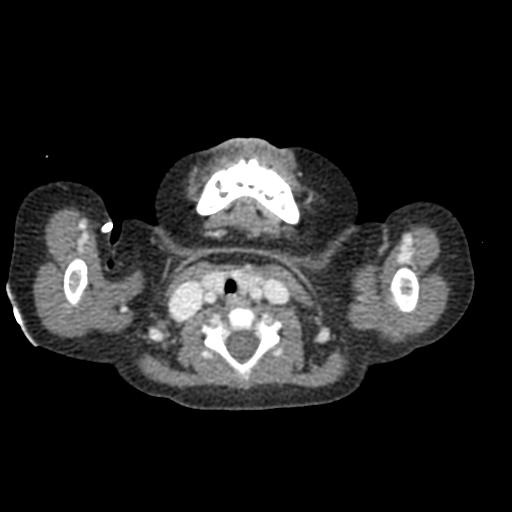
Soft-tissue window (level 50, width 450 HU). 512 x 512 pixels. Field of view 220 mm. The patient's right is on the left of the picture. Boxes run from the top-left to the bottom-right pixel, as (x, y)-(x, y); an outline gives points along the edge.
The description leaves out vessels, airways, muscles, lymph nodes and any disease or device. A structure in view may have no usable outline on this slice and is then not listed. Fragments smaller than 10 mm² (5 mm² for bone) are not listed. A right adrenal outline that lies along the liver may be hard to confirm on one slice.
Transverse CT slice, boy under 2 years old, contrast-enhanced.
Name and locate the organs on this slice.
- Spinal canal: (226, 331)-(258, 363)
- Esophagus: (236, 298)-(250, 307)
- Bones: (64, 259)-(87, 304); outline (253, 158) (260, 166) (273, 170) (289, 186) (298, 211) (298, 219) (295, 223) (289, 223) (278, 217) (250, 196) (240, 196) (212, 214) (203, 215) (198, 212) (197, 205) (206, 184) (217, 171) (227, 169) (241, 159) (247, 163); outline (216, 316) (223, 328) (228, 332) (223, 340) (225, 348) (229, 355) (239, 364) (246, 363) (256, 352) (261, 341) (261, 338) (257, 333) (257, 324) (262, 320) (268, 320) (265, 323) (268, 326) (277, 321) (281, 324) (276, 330) (276, 334) (279, 339) (258, 358) (248, 372) (242, 374) (220, 353) (208, 347) (204, 343) (207, 334) (202, 329) (204, 326) (215, 328) (218, 324) (211, 321); (229, 308)-(253, 328); (391, 268)-(418, 311)
- Skin surface: outline (242, 137) (304, 148) (325, 157) (348, 179) (359, 206) (370, 217) (381, 217) (415, 202) (430, 202) (449, 211) (464, 232) (473, 269) (471, 297) (457, 322) (435, 341) (375, 367) (354, 390) (340, 399) (313, 406) (245, 411) (198, 409) (148, 394) (106, 365) (48, 350) (24, 333) (10, 305) (6, 279) (16, 217) (29, 193) (52, 182) (74, 182) (92, 190) (117, 219) (141, 218) (151, 210) (162, 178) (178, 160) (225, 140)